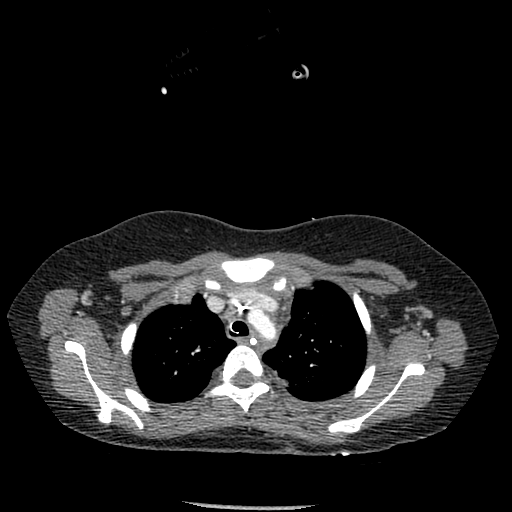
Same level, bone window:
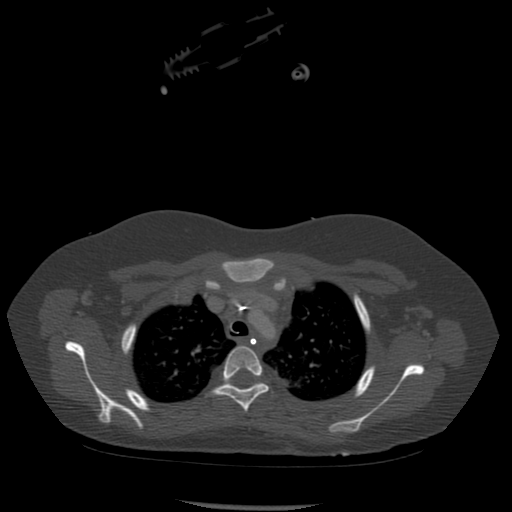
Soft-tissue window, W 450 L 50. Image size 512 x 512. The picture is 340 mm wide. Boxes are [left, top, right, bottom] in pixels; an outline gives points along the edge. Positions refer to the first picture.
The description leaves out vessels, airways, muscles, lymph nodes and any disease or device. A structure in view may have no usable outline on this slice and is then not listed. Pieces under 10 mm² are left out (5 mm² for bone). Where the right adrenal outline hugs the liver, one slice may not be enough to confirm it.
Axial CT image, 10-year-old female, IV contrast given.
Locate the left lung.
Outline 317,282 337,286 351,301 365,335 365,361 350,389 327,399 309,400 292,394 290,382 263,358 276,346 292,319 296,291 312,290; about 36.6 cm² on this slice.
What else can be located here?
- Spinal canal: outline 240,371 249,372 253,376 254,380 249,386 242,388 234,383 233,378
- Right lung: outline 198,294 221,321 229,340 229,351 194,397 172,402 151,399 142,391 132,365 140,325 160,308 188,305; about 32.9 cm² on this slice
- Esophagus: [243, 336, 261, 346]
- Right breast: outline 156,211 199,214 224,222 232,230 221,242 189,248 133,249 115,246 106,241 105,236 113,227 136,216; about 16.9 cm² on this slice
- Left breast: outline 338,215 363,215 381,218 409,230 414,235 415,239 409,243 390,243 327,233 318,230 314,226 315,221 320,218; about 8.8 cm² on this slice
- Skeleton: outline 67,341 74,341 81,344 85,351 85,362 87,370 92,380 106,395 118,403 131,409 142,423 141,428 128,414 115,407 110,412 110,421 104,422 99,419 98,414 100,412 100,402 98,400 98,397 84,372 83,364 79,356 73,352 66,351 64,345; outline 132,324 136,327 135,334 129,349 126,353 124,353 121,347 122,335 124,331; outline 127,389 132,389 136,391 145,399 148,408 147,411 138,409 128,399 125,393; [205, 280, 219, 289]; outline 240,345 250,348 256,354 262,371 260,375 255,376 245,367 241,367 230,378 229,383 240,389 248,388 260,382 268,386 267,391 256,397 247,410 244,410 232,398 226,395 216,395 212,392 213,389 225,382 222,372 226,359 231,351; outline 254,258 265,258 270,260 273,263 273,266 262,277 252,282 236,282 227,275 222,267 222,263 225,261 241,261 250,260; [274, 278, 285, 290]; outline 411,363 420,363 423,366 424,372 420,375 407,376 400,383 390,398 365,418 356,431 330,431 328,427 335,422 357,418 367,413 372,408 374,408 394,388 398,383 406,366; outline 355,295 362,301 367,310 370,321 369,330 365,328 360,319 354,304 353,299; outline 371,366 374,369 374,373 370,384 361,395 357,396 356,387 358,381 363,373
- Outer skin contour: outline 161,210 191,212 250,229 279,228 341,214 376,216 395,222 451,260 480,290 495,325 495,343 487,363 464,403 443,428 416,441 374,453 274,455 154,451 111,445 83,435 56,415 30,376 10,326 10,307 32,274 58,249 134,216